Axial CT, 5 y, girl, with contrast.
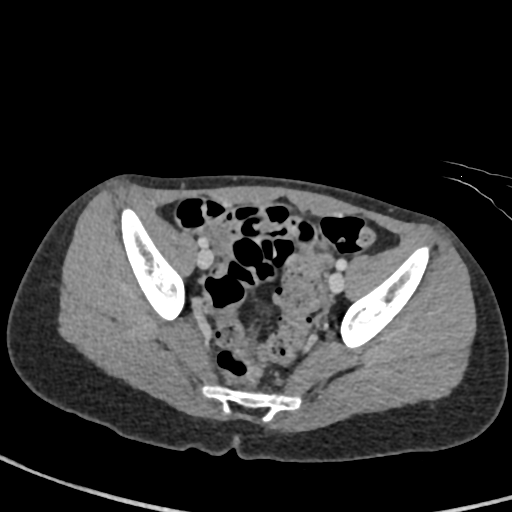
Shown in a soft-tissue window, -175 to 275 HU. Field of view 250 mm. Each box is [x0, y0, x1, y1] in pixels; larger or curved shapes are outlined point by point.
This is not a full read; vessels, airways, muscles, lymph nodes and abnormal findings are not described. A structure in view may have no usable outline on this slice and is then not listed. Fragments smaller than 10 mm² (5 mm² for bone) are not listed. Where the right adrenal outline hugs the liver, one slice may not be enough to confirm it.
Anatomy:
[{"structure": "small bowel", "location": ["outline 189,196 214,199 228,207 284,204 293,215 312,224 314,242 297,246 274,279 248,289 245,300 235,313 212,317 203,296 204,278 212,265 228,259 230,241 216,229 192,232 177,223 174,208 181,199"]},
{"structure": "large bowel", "location": ["outline 302,247 311,248 318,254 330,253 335,261 330,270 320,274 323,300 311,314 313,324 295,360 289,365 262,363 233,347 218,345 213,331 216,320 225,315 235,316 245,328 259,319 261,325 256,336 259,343 277,328 276,319 281,311 273,302 273,289 279,284 288,260", "outline 346,215 358,215 362,217 375,231 377,235 375,241 359,253 346,255 339,254 333,247 327,249 319,247 315,230 315,224 318,220 323,216"]},
{"structure": "rectum", "location": ["outline 224,348 231,348 245,358 256,362 260,366 262,371 260,379 255,384 249,385 226,376 218,368 216,364 216,355 221,349"]},
{"structure": "uterus with cervix", "location": ["[260, 301, 271, 315]"]},
{"structure": "bone", "location": ["outline 126,210 132,211 137,216 159,253 183,283 183,304 178,314 172,319 166,319 155,310 132,269 122,236 122,214", "outline 207,386 223,388 236,392 297,398 299,400 299,404 293,409 279,410 266,420 265,416 270,410 268,406 247,405 229,399 225,402 228,408 228,410 226,411 224,409 224,403 222,401 215,397 210,397 204,392 204,388", "outline 420,248 427,250 427,262 418,284 407,301 375,335 361,345 348,346 341,333 342,321 348,309 384,282"]},
{"structure": "body surface (skin)", "location": ["outline 125,174 162,177 260,175 304,180 357,192 440,221 459,238 482,269 510,336 510,390 496,417 473,439 438,451 338,463 286,463 173,450 141,443 42,400 21,380 6,347 5,329 14,296 30,260 59,215 89,189"]}]